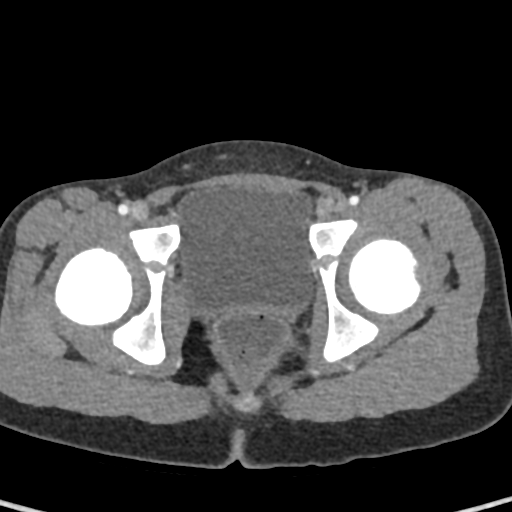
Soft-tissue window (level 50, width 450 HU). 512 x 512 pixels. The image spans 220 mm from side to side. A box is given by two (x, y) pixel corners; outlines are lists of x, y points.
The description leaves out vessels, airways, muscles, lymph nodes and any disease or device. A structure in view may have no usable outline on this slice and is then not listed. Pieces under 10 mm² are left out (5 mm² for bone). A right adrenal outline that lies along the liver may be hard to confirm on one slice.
CT, axial slice, boy, 6 years old, with contrast.
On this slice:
Upper right femur: outline (92, 249) (108, 251) (123, 264) (130, 277) (131, 298) (127, 308) (118, 318) (87, 325) (69, 318) (58, 308) (56, 293) (68, 263) (78, 254); area 8.4 cm². The bladder is at outline (217, 186) (292, 190) (309, 198) (307, 247) (312, 292) (306, 306) (296, 310) (254, 305) (202, 311) (192, 304) (183, 282) (178, 205) (191, 192); area 28.2 cm². Rectum at outline (242, 309) (270, 312) (287, 323) (289, 332) (279, 357) (261, 380) (247, 391) (240, 389) (229, 374) (214, 335) (214, 325) (220, 317); area 8.1 cm². The upper left femur is at outline (380, 239) (398, 241) (410, 250) (416, 261) (412, 274) (420, 286) (411, 304) (389, 313) (373, 311) (360, 303) (353, 294) (349, 281) (349, 269) (356, 253) (369, 242); area 7.7 cm². The remaining bones are at outline (147, 268) (154, 273) (165, 272) (160, 306) (160, 329) (165, 356) (157, 364) (145, 364) (113, 343) (113, 333) (134, 316) (139, 315) (150, 301) (151, 288) (146, 272); (129, 224)-(180, 265); (309, 219)-(357, 258); outline (335, 260) (337, 265) (334, 276) (334, 291) (337, 300) (350, 312) (361, 316) (375, 325) (378, 331) (371, 341) (348, 355) (334, 361) (328, 361) (324, 357) (329, 324) (328, 302) (319, 269) (321, 267) (327, 269). Body surface (skin) at outline (230, 140) (291, 144) (353, 166) (400, 171) (438, 180) (470, 196) (493, 227) (510, 278) (510, 283) (507, 283) (511, 308) (510, 413) (477, 434) (436, 447) (332, 466) (282, 469) (200, 469) (153, 464) (91, 453) (2, 429) (1, 218) (29, 196) (51, 186) (129, 174) (184, 150).